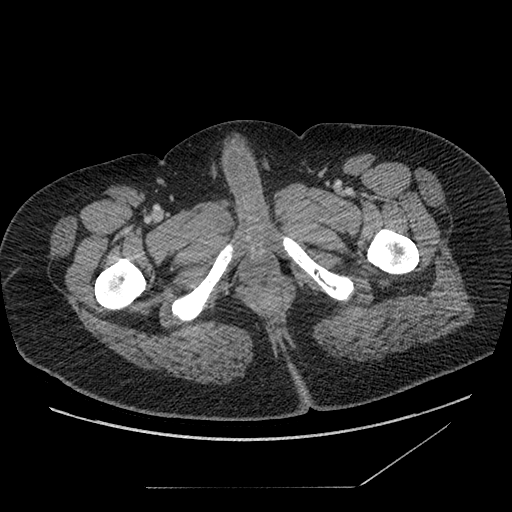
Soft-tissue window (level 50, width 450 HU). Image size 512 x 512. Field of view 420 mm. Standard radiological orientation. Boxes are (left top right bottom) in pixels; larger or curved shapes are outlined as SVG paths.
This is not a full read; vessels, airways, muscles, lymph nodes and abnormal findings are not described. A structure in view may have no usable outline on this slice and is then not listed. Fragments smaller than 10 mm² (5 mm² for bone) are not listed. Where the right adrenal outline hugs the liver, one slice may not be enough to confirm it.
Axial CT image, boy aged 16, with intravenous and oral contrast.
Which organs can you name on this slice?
Right proximal femur and left proximal femur.
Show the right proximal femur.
At (95 259 145 309).
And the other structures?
- Left proximal femur: (368 229 418 274)
- Other bones: outline M227 246L231 248V257L224 271L209 293L201 310L191 319L180 318L173 312L172 305L175 301L191 293L202 282L212 268L218 255Z; outline M286 238H290L294 241L318 265L333 274L347 278L352 284V289L348 296L345 299H337L331 296L289 254L284 246V240Z
- Skin surface: outline M234 120L270 122L295 132L327 122L409 126L450 141L481 164L498 183L510 220V290L491 351L466 367L379 401L336 411H309L287 419L239 423L171 419L128 411L78 393L31 365L16 344L1 290V236L18 209L34 193L62 176L131 154L161 156L201 130Z